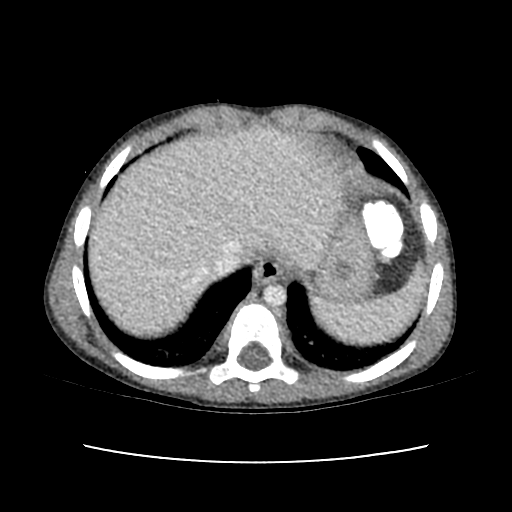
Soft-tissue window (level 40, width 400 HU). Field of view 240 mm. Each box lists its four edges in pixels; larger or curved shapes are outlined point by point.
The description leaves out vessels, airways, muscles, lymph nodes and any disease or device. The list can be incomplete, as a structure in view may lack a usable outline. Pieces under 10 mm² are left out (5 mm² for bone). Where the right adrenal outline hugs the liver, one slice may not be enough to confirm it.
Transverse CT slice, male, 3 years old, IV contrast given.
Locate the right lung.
Outline (245, 269) (250, 274) (249, 290) (232, 310) (208, 349) (199, 358) (189, 362) (155, 364) (138, 359) (122, 349) (102, 328) (94, 312) (88, 287) (89, 285) (107, 319) (119, 331) (137, 340) (158, 341) (176, 334) (188, 322) (212, 286); 10.9 cm².
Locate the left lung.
Outline (292, 285) (298, 285) (303, 290) (308, 312) (314, 328) (318, 332) (329, 342) (336, 344) (346, 352) (350, 350) (367, 354) (371, 352) (372, 360) (366, 364) (342, 368) (328, 363) (318, 363) (305, 357) (297, 347) (294, 340) (295, 334) (287, 321) (288, 289); outline (361, 149) (370, 150) (378, 156) (393, 171) (400, 182) (400, 186) (395, 185) (369, 171) (359, 155) (359, 151); 7.1 cm².
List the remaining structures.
Liver: outline (248, 127) (283, 127) (312, 134) (315, 156) (341, 185) (342, 207) (319, 261) (311, 269) (306, 269) (288, 264) (268, 251) (258, 252) (241, 267) (212, 280) (170, 331) (143, 336) (125, 330) (99, 301) (88, 263) (90, 235) (106, 196) (131, 164) (157, 146) (204, 132); 77.8 cm²
Spinal canal: outline (252, 341) (262, 343) (269, 351) (270, 362) (263, 369) (247, 369) (242, 366) (238, 361) (238, 355) (242, 347) (246, 343)
Esophagus: outline (264, 260) (272, 260) (280, 265) (283, 272) (283, 276) (280, 280) (263, 285) (256, 284) (253, 281) (252, 275) (255, 266) (257, 263); 1.4 cm²
Spleen: outline (419, 259) (424, 268) (423, 299) (411, 322) (395, 336) (377, 343) (354, 344) (332, 336) (315, 320) (311, 306) (312, 298) (353, 302) (386, 296) (406, 284); 10.2 cm²
Stomach: outline (345, 207) (350, 208) (359, 221) (375, 268) (376, 281) (372, 291) (364, 297) (351, 300) (330, 299) (317, 289) (316, 277); 8.2 cm²
Large intestine: outline (372, 199) (385, 199) (392, 203) (403, 224) (404, 236) (401, 250) (394, 260) (386, 265) (381, 264) (375, 259) (362, 222) (361, 204); 4.8 cm²
Bones: outline (74, 266) (80, 270) (83, 277) (83, 282) (88, 300) (89, 315) (87, 315) (83, 311) (73, 287) (72, 270); outline (85, 207) (87, 207) (90, 211) (90, 222) (83, 242) (80, 245) (77, 245) (74, 241) (75, 221) (80, 211); outline (127, 147) (129, 147) (129, 151) (123, 163) (117, 172) (102, 187) (100, 185) (100, 182) (106, 168) (113, 159); outline (117, 353) (120, 353) (137, 362) (146, 365) (179, 370) (181, 373) (175, 377) (166, 379) (147, 378) (134, 373) (119, 362) (115, 357) (115, 354); outline (250, 304) (263, 306) (274, 317) (281, 344) (279, 356) (282, 364) (297, 374) (294, 382) (288, 383) (282, 379) (270, 377) (257, 382) (259, 388) (256, 391) (251, 391) (249, 387) (251, 383) (239, 377) (225, 379) (218, 384) (211, 380) (212, 369) (227, 360) (231, 327) (238, 312) with a hole (250, 340) (261, 342) (273, 358) (273, 362) (269, 366) (259, 371) (248, 370) (236, 361) (239, 351); outline (413, 341) (415, 342) (415, 345) (409, 354) (397, 365) (383, 374) (363, 382) (349, 381) (346, 379) (348, 376) (352, 374) (356, 374) (367, 370); outline (375, 140) (379, 142) (400, 163) (407, 177) (407, 180) (405, 182) (378, 152) (373, 144); outline (422, 204) (426, 204) (430, 208) (436, 219) (436, 236) (432, 242) (428, 239) (421, 221) (420, 207); outline (438, 263) (441, 265) (443, 270) (442, 283) (438, 298) (432, 310) (428, 313) (427, 302) (430, 279) (433, 269)
Skin surface: outline (203, 103) (319, 106) (369, 124) (401, 150) (434, 195) (447, 224) (453, 250) (455, 322) (449, 342) (432, 365) (401, 383) (343, 401) (286, 409) (222, 409) (130, 387) (94, 368) (66, 346) (48, 318) (44, 287) (58, 237) (78, 191) (108, 149) (131, 128) (158, 114)